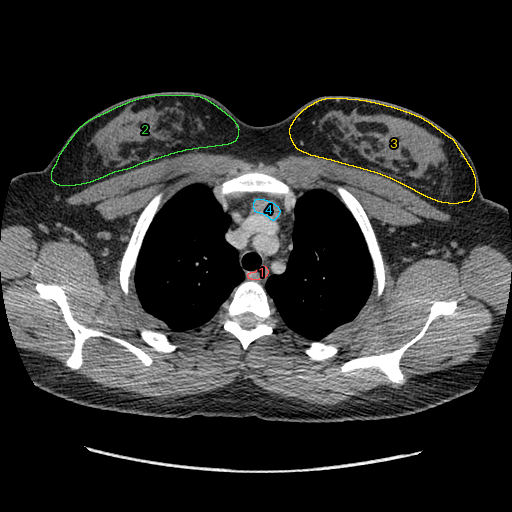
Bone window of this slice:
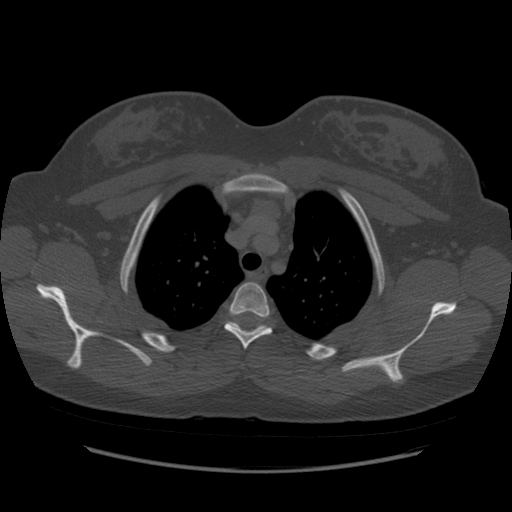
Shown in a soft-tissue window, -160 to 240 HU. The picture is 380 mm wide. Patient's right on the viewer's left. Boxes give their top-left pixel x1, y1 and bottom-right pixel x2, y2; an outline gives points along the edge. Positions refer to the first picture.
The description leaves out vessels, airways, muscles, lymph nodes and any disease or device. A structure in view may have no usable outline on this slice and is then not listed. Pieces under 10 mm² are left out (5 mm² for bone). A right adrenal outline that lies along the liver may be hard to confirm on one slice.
Axial CT, 14 y, female, with intravenous and oral contrast.
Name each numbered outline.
1: esophagus
2: right breast
3: left breast
4: thymus
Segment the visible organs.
- Vertebral canal: x1=240 y1=313 x2=257 y2=326
- Right lung: outline [196, 184, 204, 186, 229, 217, 223, 234, 227, 243, 224, 259, 227, 269, 239, 282, 206, 321, 180, 331, 142, 306, 136, 288, 136, 266, 146, 234, 157, 214, 181, 190]
- Left lung: outline [314, 190, 327, 192, 347, 210, 359, 228, 371, 261, 371, 288, 365, 302, 352, 319, 337, 325, 319, 339, 306, 337, 288, 326, 274, 301, 274, 278, 286, 270, 294, 249, 292, 234, 296, 203]
- Thymus: x1=253 y1=198 x2=280 y2=220
- Esophagus: x1=247 y1=265 x2=268 y2=279
- Right breast: outline [154, 95, 194, 95, 207, 99, 235, 121, 239, 129, 236, 140, 171, 153, 86, 183, 59, 185, 51, 180, 51, 171, 59, 154, 80, 126, 117, 106]
- Left breast: outline [325, 98, 375, 102, 409, 112, 431, 123, 454, 140, 471, 167, 475, 177, 472, 198, 458, 203, 437, 201, 379, 173, 297, 149, 290, 138, 290, 125, 303, 109]
- Bone: outline [39, 283, 44, 285, 56, 285, 60, 287, 62, 286, 61, 288, 66, 297, 66, 301, 72, 318, 86, 329, 97, 331, 103, 334, 92, 336, 91, 335, 82, 342, 82, 359, 81, 364, 77, 368, 73, 368, 67, 364, 68, 359, 74, 351, 76, 339, 75, 334, 65, 321, 64, 315, 59, 305, 53, 299, 50, 300, 40, 297, 39, 292, 35, 288]; outline [113, 338, 127, 342, 149, 356, 151, 360, 149, 365, 145, 365, 126, 346, 114, 340]; outline [157, 197, 159, 199, 157, 207, 141, 239, 135, 260, 129, 270, 129, 274, 127, 277, 127, 291, 124, 291, 120, 282, 120, 269, 122, 260, 128, 248, 140, 216, 148, 205]; outline [145, 331, 162, 334, 165, 340, 171, 346, 174, 347, 173, 350, 167, 352, 157, 350, 143, 338, 142, 334]; x1=222 y1=173 x2=287 y2=193; outline [227, 321, 234, 321, 243, 330, 247, 331, 255, 329, 260, 324, 268, 326, 272, 330, 269, 334, 261, 335, 251, 341, 245, 348, 234, 334, 224, 328, 224, 324]; x1=229 y1=282 x2=269 y2=317; x1=307 y1=343 x2=335 y2=359; outline [341, 189, 350, 194, 361, 206, 375, 237, 384, 270, 384, 283, 381, 292, 378, 288, 376, 267, 367, 240, 358, 221, 344, 201, 340, 193]; outline [437, 301, 454, 301, 456, 303, 456, 308, 452, 314, 440, 314, 436, 316, 429, 323, 423, 335, 404, 350, 398, 361, 398, 368, 402, 375, 400, 380, 396, 382, 392, 381, 387, 374, 377, 365, 342, 371, 342, 366, 352, 360, 391, 353, 410, 342, 423, 329, 428, 320, 431, 307, 434, 302]
- Body surface (skin): outline [158, 92, 204, 94, 242, 121, 255, 126, 274, 124, 306, 103, 324, 96, 370, 98, 421, 114, 453, 136, 470, 157, 482, 192, 500, 205, 510, 219, 510, 294, 493, 349, 475, 385, 459, 397, 416, 413, 385, 419, 329, 422, 139, 415, 81, 405, 37, 385, 16, 344, 1, 294, 1, 218, 10, 187, 18, 176, 47, 165, 69, 136, 95, 114, 123, 100]